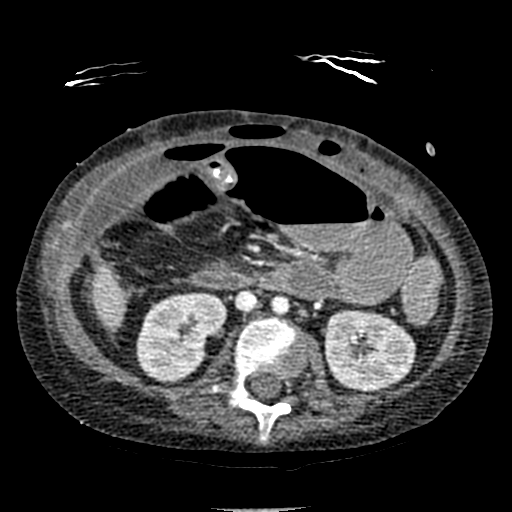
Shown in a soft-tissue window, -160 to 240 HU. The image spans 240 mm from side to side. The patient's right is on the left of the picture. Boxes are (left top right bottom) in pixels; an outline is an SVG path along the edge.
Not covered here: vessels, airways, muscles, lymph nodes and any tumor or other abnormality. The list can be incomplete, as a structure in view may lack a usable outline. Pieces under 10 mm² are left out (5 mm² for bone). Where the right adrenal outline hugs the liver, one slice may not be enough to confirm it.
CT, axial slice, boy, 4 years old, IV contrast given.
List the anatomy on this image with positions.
Liver: (92 264 126 329). Duodenum at (189 270 253 288). Small intestine: outline M190 171L200 174L211 184L218 196L220 206L213 211L172 227L166 228L156 224L146 213L144 208L146 201L171 180Z; outline M383 222H394L406 231L414 255L401 286L381 301L358 304L334 298H304L267 290L256 282L259 274L300 259H312L333 267L366 230Z. The large intestine is at outline M239 144H276L311 156L360 183L386 206L389 214L363 229L339 254L318 255L307 251L283 237L272 225L227 200L208 178L205 164L223 150Z; (402 255 441 326). The right kidney is at outline M183 293L215 296L225 307V319L222 326L204 340L202 358L192 372L178 380L160 381L148 375L141 367L136 351L137 339L149 310L161 300Z. Left kidney at outline M343 310L382 316L398 324L410 335L415 344V356L410 369L401 379L374 391L349 388L336 379L326 360L325 337L330 318Z. Bones: (206 384 222 393); outline M268 319H275L285 324L293 331V338L277 352L271 362L256 361V367L244 376L241 383L249 399L266 406L286 403L290 409L287 413L276 417L269 428V437L266 441H261L258 436L260 422L256 415L248 409L233 404L231 400L233 398L232 392L239 383L240 372L236 358L240 337L252 322Z. Skin surface at outline M202 110L302 117L354 130L418 167L457 210L485 264L492 297V326L487 348L472 378L432 420L391 439L348 450L281 453L178 450L127 441L96 431L70 415L42 386L22 347L16 295L34 230L50 197L77 164L112 138L156 118Z.